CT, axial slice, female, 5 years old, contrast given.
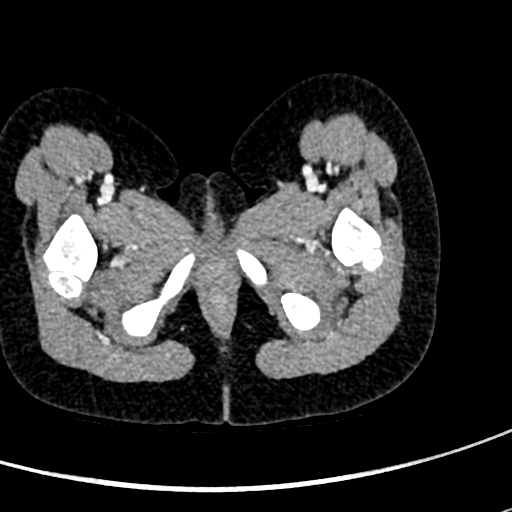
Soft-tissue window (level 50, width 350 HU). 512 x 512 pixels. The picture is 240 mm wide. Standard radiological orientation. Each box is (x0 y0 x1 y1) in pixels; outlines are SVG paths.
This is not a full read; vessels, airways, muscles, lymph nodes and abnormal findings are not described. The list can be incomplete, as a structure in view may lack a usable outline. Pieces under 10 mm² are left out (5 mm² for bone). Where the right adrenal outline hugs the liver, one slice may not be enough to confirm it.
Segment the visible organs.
[{"structure": "rectum", "location": ["(208 290 230 315)"]},
{"structure": "right proximal femur", "location": ["outline M72 214L80 216L85 223L97 245L98 255L92 274L81 293L68 298L57 293L52 287L48 278L49 269L44 262V254L61 225Z"]},
{"structure": "left proximal femur", "location": ["(331 207 383 271)"]},
{"structure": "other bones", "location": ["outline M189 254H192L194 259L181 288L162 305L149 332L143 336L128 333L122 323L124 313L137 305L158 299L162 294V290L172 270Z", "outline M238 250H243L251 254L260 263L265 271L266 278L264 283H255L244 271L240 264L237 254Z", "(281 293 319 330)"]},
{"structure": "outer skin contour", "location": ["outline M323 72L355 74L383 89L409 122L429 169L437 202L441 244L436 319L429 346L411 375L387 395L351 411L255 426L146 425L113 421L59 409L26 391L1 362V121L36 92L60 86L83 88L112 101L149 127L185 170L210 172L228 161L242 132L268 103L298 81Z"]}]